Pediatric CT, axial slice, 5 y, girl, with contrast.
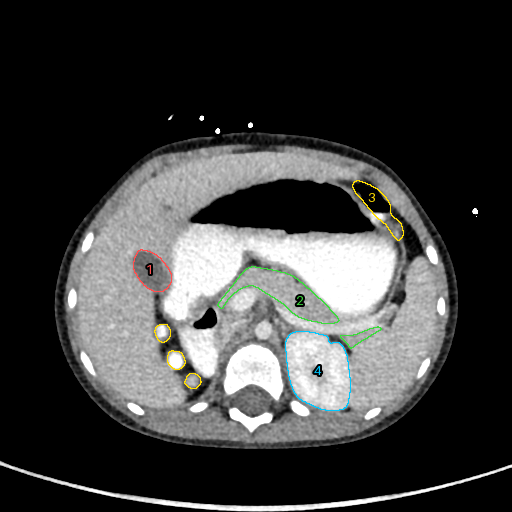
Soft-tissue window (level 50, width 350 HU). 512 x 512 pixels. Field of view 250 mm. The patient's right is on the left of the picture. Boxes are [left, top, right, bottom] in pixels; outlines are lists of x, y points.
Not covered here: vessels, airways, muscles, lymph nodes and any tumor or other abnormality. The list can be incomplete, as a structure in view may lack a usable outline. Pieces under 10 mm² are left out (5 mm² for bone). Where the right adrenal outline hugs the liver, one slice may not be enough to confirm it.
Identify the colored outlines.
1: gallbladder
2: pancreas
3: large intestine
4: left kidney
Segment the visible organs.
Spinal canal: [236, 386, 269, 416]
Liver: outline 252,152 297,154 350,168 357,177 276,176 232,187 205,200 183,219 167,244 165,259 152,249 137,248 131,258 131,271 152,296 155,343 187,394 182,404 171,407 152,407 132,401 101,377 82,336 78,300 94,240 108,218 154,176 205,158
Gallbladder: [133, 249, 171, 291]
Spleen: outline 418,257 429,264 436,288 433,327 425,355 410,380 392,398 372,407 352,409 349,405 352,388 349,356 356,346 394,322 406,299 408,269
Stomach: outline 288,178 324,178 343,185 385,227 395,244 397,261 379,307 359,319 345,318 297,275 252,258 223,294 197,314 179,324 168,320 161,310 161,297 173,281 168,248 182,223 203,204 226,192 257,182
Pancreas: outline 251,266 277,270 294,276 320,298 339,320 334,323 321,323 298,317 282,303 252,285 239,289 220,308 217,305 218,302 239,275; [340, 326, 381, 348]
Duodenum: [177, 305, 220, 376]
Large intestine: [154, 324, 170, 342]; [167, 350, 185, 369]; [184, 373, 201, 388]; outline 356,180 370,184 377,188 386,197 390,204 391,214 401,223 402,226 403,235 399,240 397,240 392,235 386,225 372,213 355,193 352,184
Left kidney: outline 295,331 323,334 331,343 339,342 343,346 350,377 348,403 343,409 320,409 302,401 294,393 288,376 285,341 288,335
Bones: [68, 291, 75, 306]; [81, 354, 93, 372]; [82, 234, 92, 250]; [129, 404, 141, 413]; [192, 402, 205, 411]; [224, 345, 281, 397]; outline 232,409 237,409 243,414 250,417 259,416 265,413 269,414 271,417 267,422 262,423 251,430 241,422 231,417 230,411; [292, 402, 307, 415]; [366, 408, 378, 418]; [419, 360, 428, 374]; [427, 247, 437, 262]; [438, 300, 444, 312]
Skin surface: outline 240,131 316,137 373,156 388,166 412,192 449,253 457,284 457,319 445,361 430,387 407,413 360,441 265,448 162,442 122,425 103,411 81,386 62,350 54,310 56,282 68,243 88,211 133,163 148,152 187,138